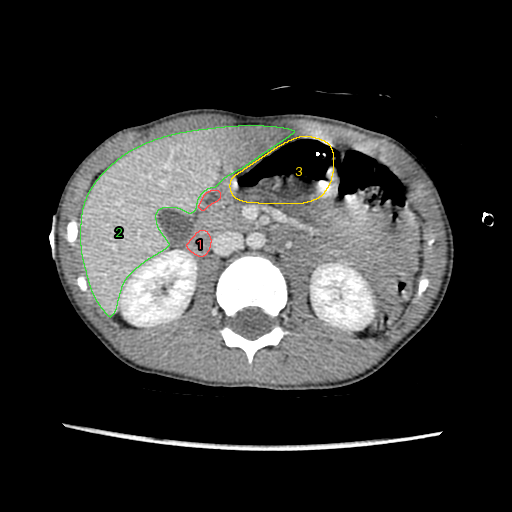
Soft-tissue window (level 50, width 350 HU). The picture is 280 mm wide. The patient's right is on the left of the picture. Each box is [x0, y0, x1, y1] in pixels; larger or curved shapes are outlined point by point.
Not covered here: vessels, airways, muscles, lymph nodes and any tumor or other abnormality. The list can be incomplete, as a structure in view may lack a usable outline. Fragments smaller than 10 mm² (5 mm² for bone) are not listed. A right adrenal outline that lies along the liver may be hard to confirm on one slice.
Axial CT, male aged 7, contrast-enhanced.
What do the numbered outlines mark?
1: duodenum
2: liver
3: stomach
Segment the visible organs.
The spinal canal is at [234, 308, 270, 337]. Liver: outline 238,125 276,126 294,132 215,187 205,190 193,212 176,207 159,209 155,215 156,223 169,245 126,278 116,309 108,316 91,291 80,245 82,208 95,181 118,158 146,142 179,132. Gallbladder: [158, 210, 194, 241]. The stomach is at outline 299,136 319,138 332,149 331,181 321,196 303,203 258,203 242,201 232,195 229,184 235,174 277,146. Pancreas: [201, 202, 249, 230]. The duodenum is at [186, 230, 211, 256]; [198, 190, 220, 210]. Small intestine at outline 328,193 335,208 361,210 379,218 394,232 414,213 419,231 419,260 411,295 404,307 392,302 379,303 368,278 350,263 338,259 302,261 273,242 271,234 278,226 307,234 313,232 309,223 292,217 282,206 308,204. The large intestine is at outline 339,144 377,156 401,176 407,185 411,204 407,215 397,227 390,227 381,217 361,207 338,205 334,201 332,187; [371, 304, 398, 334]. Right kidney: outline 171,250 190,253 197,265 195,286 187,306 178,318 160,325 141,327 130,323 120,310 124,287 142,266. The left kidney is at outline 330,262 345,264 353,268 362,276 371,290 374,314 367,326 360,330 350,331 330,325 323,321 313,309 310,296 312,272 319,265. The skeleton is at [67, 222, 77, 242]; [77, 277, 86, 290]; outline 245,256 264,258 281,273 285,283 286,302 275,315 266,312 258,305 245,306 233,314 228,314 219,304 216,291 221,275 234,261; outline 276,328 278,328 282,333 278,343 276,345 268,344 257,349 254,352 251,361 248,359 247,354 244,350 240,347 226,345 222,334 222,332 225,329 228,329 247,340 253,341 263,335 270,333; [419, 279, 428, 294]. Outer skin contour: outline 200,108 248,115 308,114 349,122 399,142 433,178 453,238 449,283 441,303 427,323 369,376 336,389 306,391 219,388 170,379 139,371 124,363 94,335 73,308 62,287 50,246 52,221 69,178 90,152 116,132 169,114.